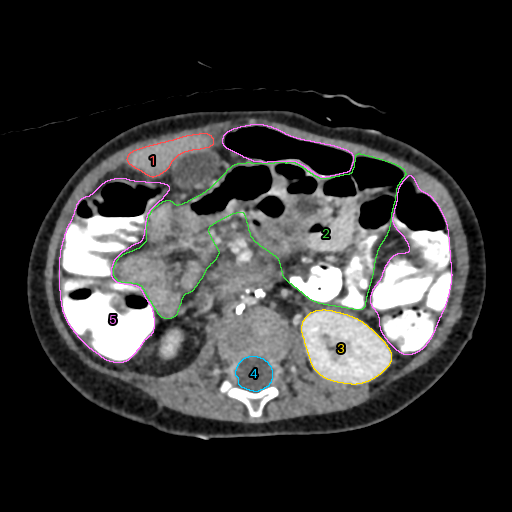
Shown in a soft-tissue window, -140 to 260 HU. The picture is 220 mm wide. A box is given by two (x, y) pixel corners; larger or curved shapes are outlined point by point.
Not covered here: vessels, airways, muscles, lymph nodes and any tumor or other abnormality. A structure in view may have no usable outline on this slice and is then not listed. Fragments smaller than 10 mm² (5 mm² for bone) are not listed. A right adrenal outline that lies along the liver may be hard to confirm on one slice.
CT, axial slice, 3-year-old boy, with contrast.
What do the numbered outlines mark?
1: liver
2: small intestine
3: left kidney
4: spinal canal
5: large intestine
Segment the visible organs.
[{"structure": "spinal canal", "location": ["(235, 356)-(272, 391)"]},
{"structure": "liver", "location": ["outline (199, 133) (207, 133) (211, 135) (213, 138) (213, 144) (209, 147) (193, 149) (179, 154) (171, 162) (169, 167) (159, 175) (153, 177) (149, 176) (129, 164) (126, 159) (128, 154) (133, 150) (182, 136)"]},
{"structure": "gallbladder", "location": ["(171, 149)-(220, 187)"]},
{"structure": "duodenum", "location": ["(215, 262)-(277, 293)"]},
{"structure": "small intestine", "location": ["outline (358, 153) (394, 163) (406, 173) (396, 189) (389, 230) (377, 251) (362, 309) (318, 303) (305, 296) (283, 277) (278, 259) (253, 240) (242, 212) (233, 213) (209, 227) (219, 253) (194, 289) (183, 296) (175, 316) (161, 317) (140, 285) (121, 282) (114, 277) (113, 267) (118, 257) (138, 248) (146, 240) (148, 215) (155, 206) (165, 200) (177, 205) (186, 202) (208, 189) (232, 165) (295, 162) (320, 178) (329, 178) (350, 173)"]},
{"structure": "large intestine", "location": ["outline (114, 178) (160, 182) (169, 186) (167, 193) (147, 214) (142, 240) (123, 251) (111, 268) (111, 275) (117, 282) (140, 287) (154, 317) (151, 335) (123, 362) (104, 359) (77, 336) (62, 311) (59, 290) (60, 249) (76, 204) (102, 183)", "outline (250, 124) (271, 126) (297, 138) (346, 149) (353, 155) (351, 168) (347, 172) (321, 177) (295, 161) (253, 161) (223, 145) (222, 138) (227, 131)", "outline (408, 175) (433, 198) (445, 218) (452, 275) (447, 301) (431, 338) (419, 351) (403, 354) (382, 334) (370, 295) (389, 259) (409, 250) (392, 221) (398, 188)"]},
{"structure": "right kidney", "location": ["(158, 327)-(184, 359)"]},
{"structure": "left kidney", "location": ["outline (322, 309) (347, 314) (371, 328) (391, 352) (389, 365) (374, 378) (356, 384) (337, 382) (320, 375) (310, 362) (301, 325) (310, 312)"]},
{"structure": "bones", "location": ["outline (226, 381) (233, 388) (238, 388) (251, 393) (258, 393) (269, 387) (274, 387) (278, 391) (278, 393) (276, 396) (269, 399) (263, 405) (260, 415) (252, 416) (250, 414) (248, 407) (242, 401) (231, 397) (226, 391) (223, 392) (221, 390) (222, 385)"]},
{"structure": "skin surface", "location": ["outline (206, 109) (284, 111) (333, 126) (377, 130) (427, 155) (453, 178) (466, 196) (481, 231) (485, 254) (481, 309) (469, 340) (451, 366) (428, 390) (400, 411) (371, 425) (336, 433) (225, 438) (180, 436) (120, 417) (95, 405) (75, 390) (48, 358) (30, 316) (27, 273) (36, 235) (53, 202) (87, 158) (120, 132) (159, 116)"]}]